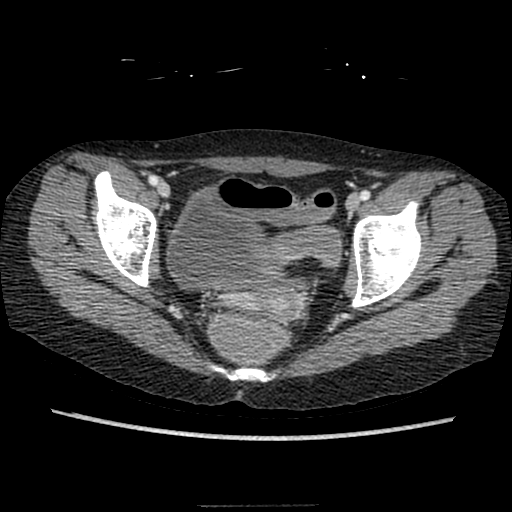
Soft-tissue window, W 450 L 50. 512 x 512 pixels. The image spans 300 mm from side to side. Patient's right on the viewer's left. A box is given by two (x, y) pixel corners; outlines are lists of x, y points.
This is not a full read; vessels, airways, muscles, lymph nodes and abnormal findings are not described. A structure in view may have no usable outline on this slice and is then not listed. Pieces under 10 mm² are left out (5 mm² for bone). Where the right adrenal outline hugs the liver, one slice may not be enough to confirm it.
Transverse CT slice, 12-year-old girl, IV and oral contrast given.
Structures:
Bladder: outline (209, 186) (213, 188) (220, 206) (258, 225) (281, 272) (282, 282) (279, 285) (190, 290) (175, 283) (166, 259) (170, 238) (187, 200). Rectum at outline (221, 311) (277, 326) (289, 334) (289, 343) (280, 353) (262, 364) (245, 365) (231, 361) (213, 347) (208, 335) (210, 318). Large bowel: outline (228, 176) (238, 176) (256, 184) (285, 186) (300, 200) (309, 197) (317, 190) (327, 188) (335, 195) (336, 208) (327, 221) (276, 225) (230, 209) (219, 201) (215, 192) (216, 185); (271, 226)-(342, 268). The uterus with cervix is at (232, 285)-(309, 321). Bone: outline (103, 171) (109, 173) (112, 187) (119, 197) (148, 209) (156, 222) (148, 263) (148, 282) (145, 286) (138, 285) (124, 275) (111, 262) (101, 244) (95, 218) (98, 211) (95, 179); (227, 368)-(269, 381); outline (411, 202) (416, 204) (414, 223) (421, 243) (414, 268) (399, 289) (371, 303) (354, 306) (352, 301) (356, 294) (358, 273) (353, 239) (357, 224) (368, 216) (398, 214). Body surface (skin): outline (232, 128) (307, 132) (390, 151) (434, 156) (466, 170) (492, 188) (510, 211) (511, 271) (510, 299) (491, 352) (478, 363) (415, 393) (314, 411) (270, 411) (237, 402) (193, 405) (145, 393) (47, 349) (11, 323) (1, 299) (1, 211) (12, 189) (25, 174) (55, 152) (81, 142) (161, 141).